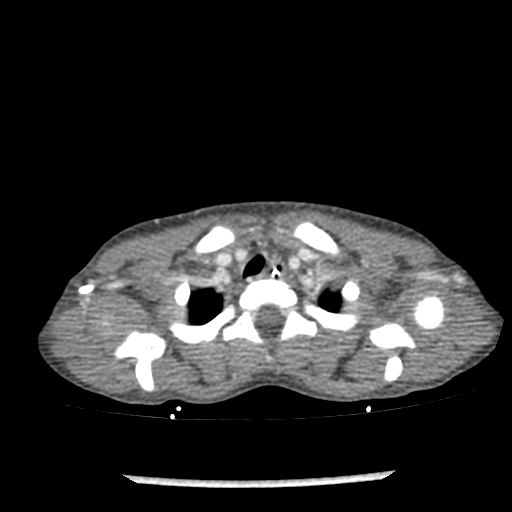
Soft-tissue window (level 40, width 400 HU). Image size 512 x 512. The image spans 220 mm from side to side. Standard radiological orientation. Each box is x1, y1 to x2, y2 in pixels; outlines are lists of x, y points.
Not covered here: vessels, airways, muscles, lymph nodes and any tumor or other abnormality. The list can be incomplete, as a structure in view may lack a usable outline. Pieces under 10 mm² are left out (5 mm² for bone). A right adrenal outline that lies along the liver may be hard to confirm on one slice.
Pediatric CT, axial slice, 2-year-old boy, IV and oral contrast given.
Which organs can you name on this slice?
Vertebral canal, right lung, left lung and esophagus.
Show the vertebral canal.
At x1=255 y1=305 x2=282 y2=332.
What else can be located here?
Right lung: x1=188 y1=288 x2=222 y2=324
Left lung: x1=318 y1=290 x2=341 y2=311
Esophagus: x1=264 y1=261 x2=285 y2=277
Bone: outline [135, 331, 141, 334, 154, 334, 164, 342, 164, 348, 161, 355, 154, 358, 150, 362, 151, 376, 153, 381, 153, 388, 150, 390, 143, 388, 136, 377, 135, 367, 138, 359, 133, 356, 118, 357, 115, 354, 117, 349, 128, 336]; outline [229, 307, 233, 309, 233, 316, 218, 329, 215, 336, 209, 341, 201, 340, 195, 343, 186, 342, 176, 336, 171, 329, 174, 323, 181, 323, 187, 326, 203, 326]; x1=174 y1=279 x2=189 y2=305; x1=196 y1=226 x2=234 y2=252; outline [268, 279, 276, 281, 280, 280, 285, 283, 295, 294, 295, 303, 287, 307, 281, 307, 272, 302, 265, 302, 255, 309, 248, 311, 252, 318, 254, 329, 261, 340, 260, 342, 254, 342, 245, 337, 224, 339, 224, 329, 233, 325, 247, 310, 240, 305, 240, 297, 246, 288, 252, 282]; outline [292, 310, 307, 321, 313, 322, 315, 324, 316, 332, 313, 335, 298, 333, 285, 339, 281, 337, 288, 314]; outline [306, 222, 325, 232, 335, 244, 337, 251, 335, 253, 332, 253, 317, 249, 294, 235, 296, 228, 300, 224]; outline [309, 305, 333, 314, 353, 315, 356, 321, 351, 327, 346, 330, 324, 327, 306, 311, 306, 306]; x1=342 y1=281 x2=359 y2=300; x1=370 y1=324 x2=414 y2=348; x1=384 y1=356 x2=402 y2=380; x1=414 y1=297 x2=443 y2=328
Body surface (skin): outline [254, 200, 331, 204, 380, 216, 418, 232, 469, 274, 495, 309, 499, 329, 493, 346, 478, 363, 446, 383, 381, 401, 326, 401, 278, 387, 263, 387, 203, 405, 179, 399, 156, 405, 130, 405, 71, 383, 46, 362, 40, 351, 39, 339, 50, 311, 74, 275, 113, 236, 153, 218, 216, 204]